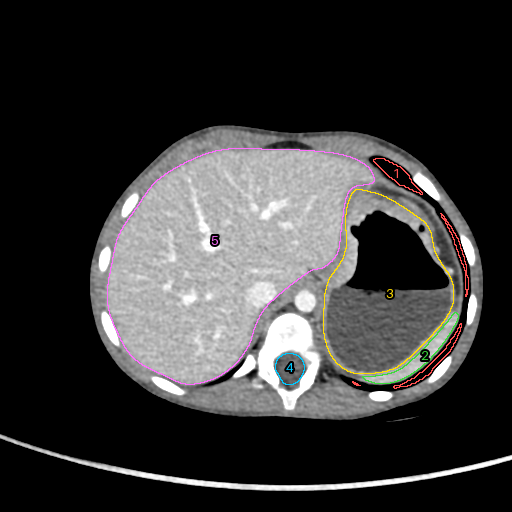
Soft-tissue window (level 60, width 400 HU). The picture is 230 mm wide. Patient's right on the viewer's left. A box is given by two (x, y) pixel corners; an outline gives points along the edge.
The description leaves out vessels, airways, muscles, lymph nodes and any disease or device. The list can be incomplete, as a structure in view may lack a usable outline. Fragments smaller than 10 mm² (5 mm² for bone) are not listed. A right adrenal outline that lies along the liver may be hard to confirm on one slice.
CT, axial slice, female aged 4, with contrast.
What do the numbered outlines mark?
1: left lung
2: spleen
3: stomach
4: spinal canal
5: liver
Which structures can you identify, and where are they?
Spinal canal: (275, 353)-(304, 384)
Left lung: outline (375, 158) (384, 158) (400, 166) (409, 175) (411, 181) (422, 192) (422, 194) (413, 191) (403, 185) (399, 185) (373, 161) (373, 159); outline (460, 323) (460, 331) (450, 351) (432, 369) (428, 375) (410, 385) (400, 386) (396, 388) (393, 387) (394, 385) (399, 385) (413, 378) (419, 372) (421, 372) (446, 347) (446, 345) (454, 335); outline (440, 213) (444, 216) (458, 238) (464, 256) (466, 264) (466, 274) (468, 277) (468, 289) (466, 296) (465, 271) (458, 255) (456, 246) (454, 244) (452, 235) (445, 221) (441, 217)
Liver: outline (228, 148) (299, 149) (343, 154) (368, 166) (374, 181) (357, 185) (348, 192) (339, 248) (332, 261) (303, 275) (267, 305) (257, 320) (249, 345) (232, 367) (213, 379) (185, 384) (142, 365) (126, 350) (108, 310) (108, 277) (118, 234) (151, 185) (188, 160)
Spleen: outline (454, 312) (458, 314) (458, 318) (451, 332) (431, 358) (416, 371) (400, 380) (390, 383) (374, 383) (365, 380) (362, 377) (386, 374) (401, 368) (428, 343)
Stomach: outline (355, 189) (386, 196) (423, 220) (431, 232) (434, 250) (453, 284) (453, 303) (441, 325) (403, 363) (375, 373) (353, 373) (342, 368) (330, 355) (323, 333) (324, 293) (329, 277) (344, 254) (346, 207)
Pancreas: outline (338, 259) (338, 262) (328, 275) (325, 283) (323, 283) (318, 276)
Skeleton: (98, 247)-(110, 271); (101, 312)-(119, 345); (121, 193)-(138, 217); (152, 376)-(184, 394); outline (287, 313) (296, 314) (307, 321) (311, 329) (312, 340) (312, 345) (308, 349) (315, 352) (319, 359) (313, 382) (297, 397) (292, 409) (285, 408) (278, 391) (259, 375) (257, 362) (248, 372) (238, 377) (234, 376) (248, 355) (251, 355) (256, 362) (258, 361) (258, 355) (264, 345) (269, 326) (276, 318) with a hole (289, 349) (298, 351) (311, 362) (300, 380) (299, 387) (290, 392) (278, 386) (279, 380) (273, 368) (274, 358); (369, 391)-(391, 401); (414, 172)-(440, 199); (428, 357)-(451, 382); (461, 235)-(474, 265); (467, 295)-(476, 324)
Outer skin contour: outline (219, 125) (288, 132) (359, 132) (394, 146) (430, 173) (467, 228) (479, 268) (479, 309) (475, 328) (460, 363) (442, 384) (405, 405) (346, 422) (288, 417) (230, 418) (201, 413) (167, 401) (143, 388) (116, 364) (100, 338) (90, 301) (90, 266) (101, 228) (120, 195) (161, 152) (190, 133)